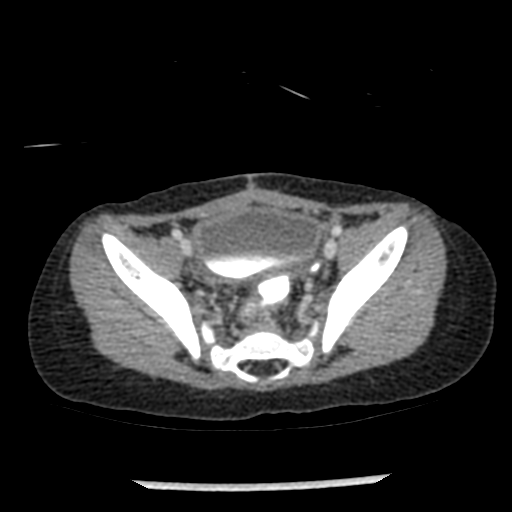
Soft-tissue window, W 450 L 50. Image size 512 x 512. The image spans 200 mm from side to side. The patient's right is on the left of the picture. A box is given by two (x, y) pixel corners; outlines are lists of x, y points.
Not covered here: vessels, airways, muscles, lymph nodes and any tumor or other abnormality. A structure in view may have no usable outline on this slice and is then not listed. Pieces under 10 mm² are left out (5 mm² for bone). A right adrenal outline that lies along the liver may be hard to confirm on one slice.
CT, axial slice, boy, younger than 2 years, with intravenous and oral contrast.
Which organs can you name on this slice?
Large intestine, urinary bladder and rectum.
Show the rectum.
At (236, 293)-(270, 324).
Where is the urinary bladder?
Outline (245, 206) (276, 208) (322, 220) (325, 228) (312, 260) (303, 266) (240, 283) (221, 281) (208, 275) (196, 260) (191, 240) (193, 224).
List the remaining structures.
- Large intestine: (250, 273)-(289, 302)
- Skeleton: outline (104, 234) (114, 236) (152, 271) (176, 286) (187, 302) (198, 337) (200, 354) (197, 358) (193, 357) (163, 318) (135, 294) (115, 272) (102, 243); (202, 324)-(214, 343); outline (256, 332) (270, 332) (288, 343) (294, 344) (306, 338) (311, 342) (313, 348) (311, 358) (306, 364) (300, 366) (293, 365) (289, 360) (280, 357) (240, 360) (236, 364) (237, 368) (256, 378) (255, 381) (247, 381) (231, 370) (215, 367) (210, 354) (211, 349) (215, 345) (225, 350) (229, 349); (273, 367)-(289, 379); (310, 323)-(317, 335); outline (400, 226) (407, 232) (407, 237) (393, 271) (354, 314) (331, 348) (327, 352) (323, 351) (322, 335) (326, 324) (327, 309) (338, 284) (379, 242)
- Outer skin contour: outline (255, 172) (282, 172) (398, 192) (429, 206) (466, 231) (485, 253) (496, 282) (491, 337) (473, 367) (446, 387) (410, 399) (340, 405) (300, 413) (262, 413) (233, 420) (192, 419) (111, 409) (73, 401) (53, 391) (39, 375) (32, 360) (28, 314) (42, 270) (64, 231) (81, 214) (101, 204) (128, 202) (186, 182)